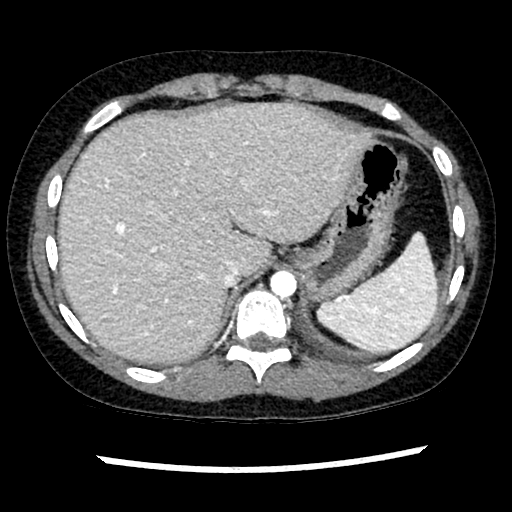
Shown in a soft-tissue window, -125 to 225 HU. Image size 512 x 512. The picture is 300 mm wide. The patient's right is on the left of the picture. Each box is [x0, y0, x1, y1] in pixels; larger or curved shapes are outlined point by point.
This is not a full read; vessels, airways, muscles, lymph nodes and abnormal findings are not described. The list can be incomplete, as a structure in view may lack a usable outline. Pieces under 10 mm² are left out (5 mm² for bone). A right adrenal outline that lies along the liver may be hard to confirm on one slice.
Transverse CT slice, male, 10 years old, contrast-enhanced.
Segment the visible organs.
The spinal canal is at [249, 332, 270, 351]. Liver at outline 244,102 298,104 350,133 371,133 372,136 359,152 339,200 318,230 299,243 273,242 266,260 229,289 215,337 203,354 185,363 161,367 126,361 105,348 83,326 72,311 62,287 57,218 70,170 82,150 101,130 126,116 142,113 189,116; 186.9 cm². The spleen is at outline 416,231 422,233 427,244 437,288 435,311 424,331 400,349 377,353 340,337 318,319 316,311 320,304 343,299 384,270 405,250; 27.9 cm². Stomach at outline 374,140 392,145 403,166 401,195 389,246 378,264 352,287 322,301 310,301 303,278 289,257 298,250 313,246 321,237 346,194 362,152; 32.0 cm². Bones at [45, 236, 57, 269]; [47, 175, 61, 206]; outline 60,304 65,306 79,322 87,341 83,340 67,323 60,311; outline 113,102 117,103 120,108 120,111 100,126 89,131 86,131 85,128 90,120 106,106; [127, 367, 164, 382]; outline 232,346 239,346 252,352 264,353 286,348 290,353 290,357 287,360 271,363 265,369 260,380 258,381 256,373 247,362 239,359 227,358 227,354; [237, 291, 286, 338]; outline 417,343 421,344 421,347 405,361 395,367 384,371 375,370 396,354; [382, 104, 399, 119]; [433, 147, 451, 174]; [449, 266, 463, 299]; [452, 206, 464, 236]. Skin surface: outline 175,50 326,50 356,54 394,67 421,82 457,116 471,137 489,179 495,208 495,257 487,298 475,333 459,362 437,386 411,401 346,417 238,423 127,413 82,395 49,365 26,327 8,265 6,215 20,160 44,115 79,81 122,60.